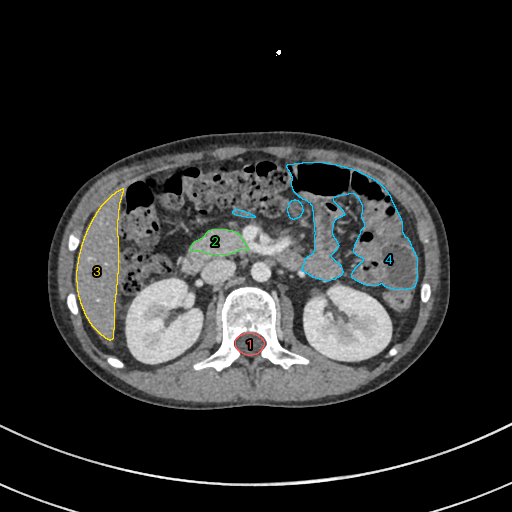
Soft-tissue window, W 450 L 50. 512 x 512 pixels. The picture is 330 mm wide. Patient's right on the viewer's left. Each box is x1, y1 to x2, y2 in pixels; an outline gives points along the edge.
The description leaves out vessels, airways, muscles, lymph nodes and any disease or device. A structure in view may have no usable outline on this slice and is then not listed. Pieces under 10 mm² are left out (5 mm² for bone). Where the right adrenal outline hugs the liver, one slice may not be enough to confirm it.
Axial CT image, male aged 5, with contrast.
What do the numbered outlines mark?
1: spinal canal
2: pancreas
3: liver
4: small intestine
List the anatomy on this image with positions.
- Spinal canal: x1=235 y1=333 x2=264 y2=355
- Liver: outline [122, 188, 117, 220, 118, 273, 114, 329, 113, 338, 109, 340, 91, 325, 84, 313, 77, 291, 76, 270, 81, 245, 93, 217, 100, 206]
- Pancreas: x1=190 y1=229 x2=248 y2=254
- Duodenum: x1=182 y1=252 x2=209 y2=274; x1=279 y1=252 x2=302 y2=270
- Small intestine: x1=232 y1=209 x2=255 y2=217; outline [302, 162, 325, 162, 351, 168, 373, 178, 385, 188, 401, 218, 402, 231, 417, 257, 414, 287, 393, 289, 381, 283, 366, 285, 351, 277, 363, 259, 353, 252, 353, 248, 364, 226, 362, 205, 353, 193, 333, 198, 345, 214, 334, 221, 332, 228, 339, 245, 331, 256, 341, 265, 342, 274, 335, 279, 323, 280, 302, 271, 304, 258, 314, 250, 313, 211, 310, 203, 293, 191, 292, 177, 286, 167, 287, 164]; x1=287 y1=199 x2=303 y2=219
- Large intestine: outline [261, 159, 273, 160, 289, 176, 287, 187, 281, 191, 285, 207, 279, 216, 271, 218, 256, 209, 222, 208, 215, 204, 204, 215, 196, 210, 187, 196, 177, 210, 167, 209, 157, 201, 155, 210, 161, 231, 151, 251, 165, 254, 172, 269, 168, 273, 150, 275, 134, 295, 126, 295, 122, 291, 121, 252, 138, 245, 120, 232, 124, 193, 129, 184, 144, 176, 152, 176, 159, 188, 169, 174, 185, 166, 197, 166, 203, 172, 218, 165, 239, 169]; x1=382 y1=289 x2=413 y2=312
- Right kidney: outline [166, 278, 182, 280, 187, 290, 180, 303, 166, 312, 164, 325, 167, 327, 180, 315, 198, 308, 202, 313, 201, 329, 195, 341, 177, 356, 159, 363, 144, 363, 138, 360, 128, 347, 125, 332, 127, 313, 140, 291]
- Left kidney: outline [334, 284, 342, 284, 368, 294, 386, 311, 391, 322, 391, 336, 386, 345, 371, 357, 358, 361, 333, 359, 317, 350, 307, 339, 303, 327, 304, 308, 317, 294, 321, 293, 327, 299, 322, 311, 325, 318, 335, 324, 344, 324, 349, 320, 327, 294, 327, 289]
- Bones: x1=68 y1=294 x2=77 y2=313; x1=69 y1=235 x2=78 y2=250; x1=108 y1=358 x2=122 y2=367; outline [244, 287, 260, 289, 273, 299, 278, 343, 285, 350, 305, 358, 307, 363, 293, 363, 287, 368, 279, 363, 273, 363, 261, 355, 266, 345, 265, 338, 256, 331, 248, 329, 234, 339, 233, 344, 239, 355, 228, 366, 220, 370, 211, 366, 194, 368, 195, 364, 209, 358, 219, 349, 222, 343, 221, 309, 223, 304, 229, 294]; x1=422 y1=284 x2=429 y2=301
- Skin surface: outline [271, 131, 317, 134, 361, 146, 394, 163, 426, 192, 443, 223, 449, 252, 449, 297, 437, 333, 425, 350, 386, 384, 364, 395, 327, 405, 180, 409, 141, 401, 113, 388, 74, 354, 52, 315, 48, 295, 48, 258, 54, 232, 67, 205, 91, 178, 136, 152, 194, 136]